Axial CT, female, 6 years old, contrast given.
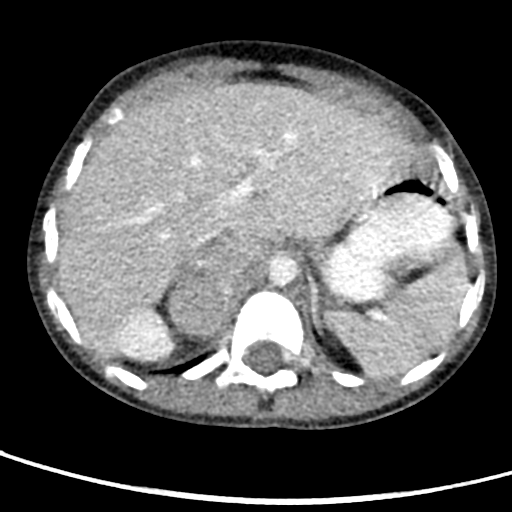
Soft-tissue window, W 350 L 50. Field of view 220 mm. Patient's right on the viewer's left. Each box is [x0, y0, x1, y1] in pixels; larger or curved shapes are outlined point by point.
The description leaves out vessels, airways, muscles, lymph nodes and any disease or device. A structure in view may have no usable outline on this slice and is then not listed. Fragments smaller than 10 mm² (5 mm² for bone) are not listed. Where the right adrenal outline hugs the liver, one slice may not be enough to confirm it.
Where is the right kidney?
At [114, 307, 173, 361].
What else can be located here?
Liver: outline 230,84 275,85 315,96 408,141 425,154 436,173 410,172 395,177 378,188 344,225 326,237 275,236 240,228 226,231 190,249 181,258 158,302 133,305 118,320 112,332 113,347 118,355 103,353 95,349 81,332 60,276 62,223 78,176 103,138 130,116 194,90
Right adrenal gland: [196, 259, 234, 269]; [218, 276, 231, 301]
Spinal canal: [246, 343, 283, 374]
Left adrenal gland: [307, 271, 321, 333]
Stomach: outline 407,175 430,177 446,186 458,219 455,231 437,258 405,274 382,298 358,303 333,296 324,285 321,274 327,253 346,237 357,215 382,187
Spleen: outline 452,237 461,246 467,268 467,287 452,338 441,349 427,354 399,373 383,378 370,377 324,322 323,312 336,309 372,320 383,319 387,298 430,269
Skeleton: [44, 209, 57, 261]; outline 51,290 62,301 69,312 78,331 80,339 79,342 77,342 72,337 60,321 57,316 57,308 55,306 52,309 49,305 48,293; [66, 141, 90, 189]; [106, 367, 146, 389]; outline 265,291 284,297 293,306 301,324 301,347 296,354 269,338 257,339 244,349 241,361 265,378 280,370 291,371 295,375 295,383 272,390 242,381 231,381 219,386 216,380 229,365 225,360 198,378 185,378 185,372 223,348 231,357 232,336 241,309 252,296; [333, 372, 362, 386]; [401, 354, 444, 384]; [434, 146, 457, 192]; outline 480,276 483,277 482,292 480,299 476,303 476,306 466,323 463,326 461,326 460,310 467,291 469,289 468,286 474,286; [465, 215, 477, 251]
Outer skin contour: outline 234,38 284,41 322,48 361,62 396,81 421,98 439,116 480,183 491,217 497,260 496,294 489,322 462,366 429,396 402,411 360,425 319,431 229,429 165,419 134,408 86,380 55,347 38,315 26,269 30,221 44,177 80,115 99,90 124,69 185,46